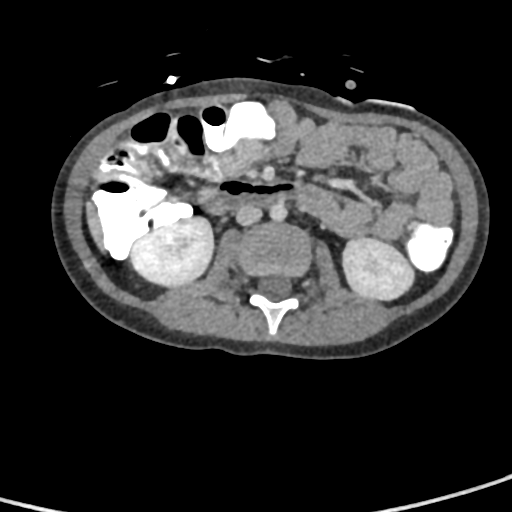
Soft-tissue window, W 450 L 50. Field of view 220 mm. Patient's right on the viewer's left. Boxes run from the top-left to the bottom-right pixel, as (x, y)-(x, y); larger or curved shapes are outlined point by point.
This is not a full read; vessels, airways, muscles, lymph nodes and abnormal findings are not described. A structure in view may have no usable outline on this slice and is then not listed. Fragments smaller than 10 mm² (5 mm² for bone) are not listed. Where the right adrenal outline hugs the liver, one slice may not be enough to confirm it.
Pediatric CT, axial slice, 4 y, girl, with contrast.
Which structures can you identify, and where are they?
Liver: outline (89, 201) (95, 205) (97, 217) (101, 225) (103, 245) (105, 248) (104, 254) (99, 250) (96, 245) (88, 227) (86, 203); area 1.0 cm²
Large bowel: outline (110, 177) (121, 178) (131, 184) (137, 190) (143, 209) (163, 201) (177, 200) (190, 203) (193, 212) (189, 216) (179, 217) (171, 223) (155, 227) (138, 236) (130, 243) (127, 256) (123, 259) (115, 259) (106, 247) (98, 207) (90, 198) (92, 183); outline (243, 101) (263, 104) (266, 112) (276, 122) (275, 138) (263, 140) (246, 137) (224, 153) (213, 153) (208, 149) (205, 142) (199, 117) (201, 110) (211, 104) (229, 107) (236, 102); (403, 220)-(453, 271); area 16.5 cm²
Small bowel: outline (279, 97) (286, 99) (298, 116) (309, 116) (318, 127) (332, 121) (347, 125) (390, 126) (399, 133) (414, 134) (437, 156) (440, 167) (451, 175) (452, 221) (433, 224) (421, 218) (411, 218) (404, 227) (401, 244) (397, 246) (372, 235) (343, 237) (330, 229) (315, 212) (290, 197) (278, 198) (267, 209) (251, 204) (212, 215) (200, 205) (179, 198) (165, 198) (144, 207) (140, 191) (127, 179) (113, 174) (92, 177) (97, 164) (124, 131) (159, 111) (171, 114) (192, 112) (200, 123) (204, 148) (215, 156) (229, 153) (244, 140) (274, 141) (277, 121) (267, 105) with a hole (353, 145) (364, 146) (367, 150) (366, 163) (387, 173) (386, 183) (391, 187) (415, 192) (418, 203) (411, 205) (392, 201) (383, 213) (375, 215) (368, 205) (321, 186) (240, 179) (255, 162) (288, 153) (296, 154) (294, 162) (300, 166) (327, 168) with a hole (171, 172) (207, 179) (215, 182) (217, 187) (203, 187) (197, 193) (169, 193) (158, 187) (157, 180); area 43.8 cm²
Right kidney: outline (196, 216) (203, 217) (209, 222) (213, 234) (212, 256) (204, 271) (191, 283) (180, 287) (164, 286) (144, 278) (130, 261) (132, 244) (157, 228) (168, 226) (182, 218); area 8.2 cm²
Vertebral canal: (258, 275)-(291, 301)
Left kidney: outline (359, 237) (384, 242) (399, 251) (408, 260) (414, 271) (414, 279) (405, 293) (392, 300) (383, 300) (361, 295) (351, 289) (344, 275) (342, 253) (349, 240); area 6.6 cm²
Bone: outline (254, 294) (263, 296) (273, 303) (278, 303) (290, 298) (294, 298) (297, 300) (298, 305) (295, 308) (288, 309) (283, 314) (277, 325) (275, 333) (271, 334) (269, 332) (269, 325) (264, 312) (259, 306) (254, 305) (250, 302) (250, 298)
Body surface (skin): outline (218, 78) (263, 78) (300, 84) (329, 92) (346, 104) (368, 103) (417, 110) (444, 126) (475, 161) (489, 204) (489, 229) (483, 256) (463, 294) (438, 319) (406, 339) (375, 353) (347, 359) (240, 355) (176, 347) (133, 333) (97, 311) (68, 276) (54, 241) (52, 196) (62, 165) (78, 141) (109, 116) (162, 90)